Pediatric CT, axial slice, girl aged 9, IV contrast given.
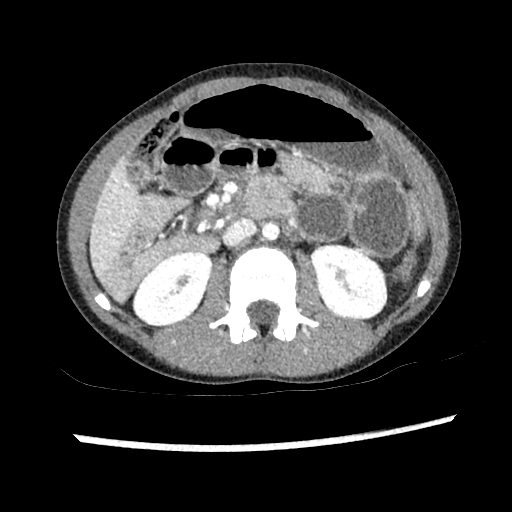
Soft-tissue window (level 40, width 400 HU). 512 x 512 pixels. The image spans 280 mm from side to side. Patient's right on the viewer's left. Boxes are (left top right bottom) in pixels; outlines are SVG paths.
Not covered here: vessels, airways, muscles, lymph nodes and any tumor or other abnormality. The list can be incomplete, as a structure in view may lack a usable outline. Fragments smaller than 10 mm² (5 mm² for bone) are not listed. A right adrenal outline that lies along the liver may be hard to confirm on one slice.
On this slice:
Vertebral canal: outline M256 300H271L279 305V315L273 322L258 323L248 316L245 309L250 303Z. Liver at outline M120 159L123 160L127 181L135 194L137 211L123 245L105 275L100 279L92 267L90 230L102 191Z; area 10.2 cm². Small bowel: outline M255 83L277 84L324 98L351 112L373 130L386 150L389 173L401 183L407 195L409 232L404 245L392 257H376L344 237L328 242L308 239L278 216L263 219L245 217L238 209L240 185L225 177L176 215L158 234L162 237L179 232H197L214 237L219 242L217 247L210 253L183 250L165 256L140 278L131 295L119 304L100 281L114 265L134 227L139 212L137 193L140 190L167 193L160 179V157L178 132L186 108L213 94Z; area 99.0 cm². The large bowel is at outline M174 109L180 110L181 115L159 151L155 180L148 187L136 188L130 182L127 175L125 159L128 150L148 127L167 112Z; outline M411 189L418 193L423 205L426 221V236L421 244V256L414 272L404 282L395 283L391 279V274L410 244L411 212L409 191Z; area 11.0 cm². The right kidney is at outline M182 252L202 253L211 260V270L199 304L189 315L169 325L158 326L144 322L133 308L134 295L141 280L163 260Z; area 12.6 cm². Left kidney at outline M323 245H341L358 249L381 269L385 278L386 302L379 312L367 318L357 319L334 312L325 305L318 290L317 276L310 258L312 251Z; area 13.0 cm². The bone is at (95 294 110 309); outline M261 247L276 249L291 262L296 274L295 306L300 314L318 324L312 327L298 323L294 337L289 341L281 340L273 334L278 325L280 308L275 302L262 298L250 302L246 307L249 326L256 332L255 336L234 343L230 339V329L226 323L214 328L209 325L228 312L226 306H230V274L234 264L247 251Z; (418 280 429 295). The body surface (skin) is at outline M267 62L308 65L346 80L385 106L428 146L447 174L457 203L461 232L457 267L446 294L421 327L391 353L357 373L315 384L248 381L205 385L181 381L129 358L98 333L77 309L65 287L58 262L56 230L60 203L66 185L83 156L110 127L136 107L197 72L228 64Z.